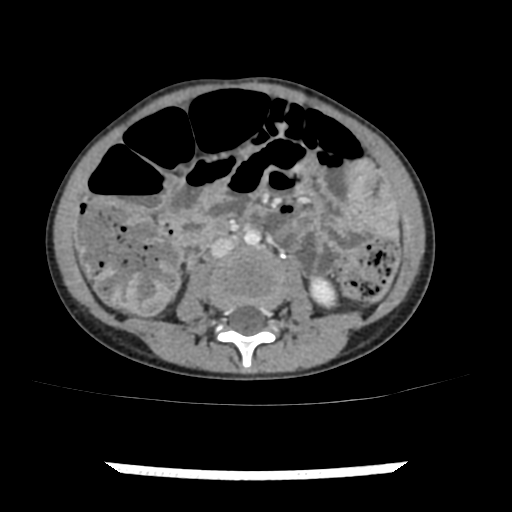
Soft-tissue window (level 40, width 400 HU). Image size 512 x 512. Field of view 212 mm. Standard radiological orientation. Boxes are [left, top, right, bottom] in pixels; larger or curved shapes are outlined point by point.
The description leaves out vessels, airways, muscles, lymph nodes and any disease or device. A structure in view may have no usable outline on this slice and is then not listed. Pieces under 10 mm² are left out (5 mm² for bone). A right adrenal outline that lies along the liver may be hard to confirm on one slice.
Axial CT image, 3 y, girl, contrast-enhanced.
Structures:
Large intestine: outline 226,87 259,90 270,97 267,117 258,130 229,151 201,152 176,170 166,170 149,162 167,177 166,192 158,211 159,222 184,250 182,279 174,299 151,317 139,317 110,307 87,281 74,244 75,214 91,169 109,145 122,140 122,132 132,122 168,105 183,106 202,92; outline 378,238 389,238 398,242 401,249 399,267 393,283 385,295 372,305 364,305 345,296 333,281 332,273 341,254 346,249 367,244
Small intestine: outline 274,95 297,100 334,116 364,143 378,161 389,184 399,215 398,238 381,235 344,247 327,275 312,274 308,278 263,225 230,217 227,234 216,237 204,254 185,261 186,249 159,216 168,189 199,156 232,152 257,134 268,121
Left kidney: [310, 276, 338, 308]
Skeleton: outline 230,330 237,332 243,336 252,336 262,331 268,331 273,334 275,338 271,342 261,342 257,344 251,353 250,364 246,367 243,364 243,356 239,348 232,341 221,341 218,339 218,335 220,333
Outer skin contour: outline 262,77 307,86 334,100 367,120 407,159 427,197 435,236 433,268 419,304 400,329 372,351 332,369 294,378 235,381 192,377 150,367 113,351 92,337 72,317 50,274 46,226 62,181 94,139 150,94 181,82